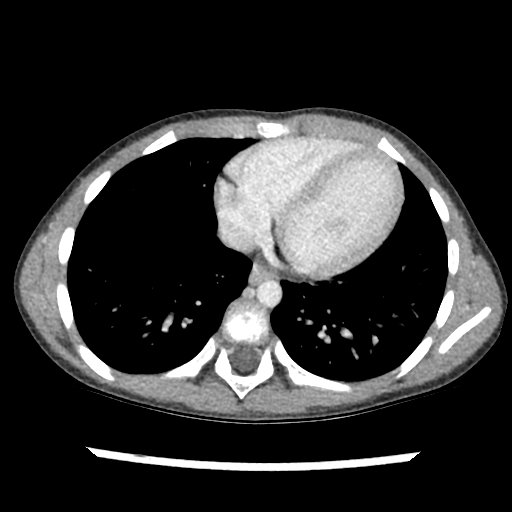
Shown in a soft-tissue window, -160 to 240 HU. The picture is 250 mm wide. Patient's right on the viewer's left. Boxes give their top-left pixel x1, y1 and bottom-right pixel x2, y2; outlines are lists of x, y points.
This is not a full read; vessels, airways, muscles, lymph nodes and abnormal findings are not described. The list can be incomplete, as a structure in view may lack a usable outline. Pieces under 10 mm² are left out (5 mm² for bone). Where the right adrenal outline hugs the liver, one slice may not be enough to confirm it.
Axial CT, 4 y, female, contrast-enhanced.
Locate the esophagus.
At x1=248 y1=263 x2=275 y2=287.
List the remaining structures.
- Vertebral canal: outline [244, 342, 252, 344, 258, 350, 259, 353, 259, 360, 257, 364, 248, 371, 242, 371, 235, 368, 230, 360, 230, 352, 232, 348, 236, 344]
- Right lung: outline [189, 138, 250, 141, 222, 165, 213, 182, 211, 200, 216, 221, 215, 236, 224, 246, 248, 259, 251, 266, 244, 287, 227, 304, 217, 328, 190, 359, 162, 371, 123, 371, 101, 359, 78, 329, 68, 289, 68, 263, 76, 230, 92, 201, 117, 172, 139, 158] with a hole [171, 309, 176, 312, 174, 322, 170, 331, 163, 334, 159, 326] with a hole [183, 316, 194, 320, 185, 329, 179, 324]
- Left lung: outline [402, 167, 427, 192, 445, 235, 447, 275, 435, 316, 414, 349, 398, 365, 383, 373, 362, 379, 314, 373, 290, 356, 272, 327, 270, 316, 284, 294, 282, 282, 311, 286, 330, 284, 372, 255, 391, 234, 402, 211, 406, 199] with a hole [323, 324, 328, 327, 332, 339, 329, 344, 316, 335] with a hole [340, 326, 352, 332, 351, 340, 340, 335]
- Heart: outline [287, 135, 323, 136, 369, 144, 386, 153, 401, 174, 403, 205, 388, 235, 359, 263, 325, 279, 289, 277, 226, 245, 218, 232, 214, 186, 222, 168, 249, 146]
- Bone: outline [60, 284, 62, 284, 66, 288, 71, 306, 72, 321, 69, 327, 65, 325, 60, 315, 57, 304, 57, 287]; x1=58 y1=228 x2=73 y2=263; outline [80, 346, 87, 348, 103, 362, 108, 367, 109, 373, 113, 379, 106, 379, 95, 372, 84, 361, 81, 356, 79, 351]; x1=84 y1=171 x2=109 y2=203; x1=143 y1=131 x2=175 y2=153; outline [210, 339, 212, 339, 214, 342, 213, 354, 200, 367, 196, 374, 192, 376, 188, 375, 180, 377, 168, 377, 166, 375, 172, 370, 192, 360, 205, 347]; outline [223, 349, 226, 352, 226, 356, 231, 369, 230, 371, 233, 375, 241, 377, 255, 375, 257, 373, 262, 356, 266, 350, 269, 350, 273, 371, 270, 376, 255, 385, 241, 398, 216, 371, 215, 364]; outline [252, 310, 254, 313, 261, 314, 261, 317, 264, 320, 265, 330, 259, 335, 259, 337, 256, 340, 237, 340, 233, 338, 226, 328, 226, 323, 234, 314, 242, 314, 247, 311, 250, 312]; x1=258 y1=122 x2=288 y2=137; outline [278, 342, 280, 342, 288, 356, 302, 369, 321, 378, 344, 384, 349, 389, 341, 391, 295, 383, 290, 377, 287, 367, 278, 359, 275, 353, 275, 347]; x1=377 y1=138 x2=404 y2=162; outline [427, 337, 430, 337, 432, 341, 423, 357, 411, 369, 403, 375, 398, 376, 401, 371, 402, 364]; x1=430 y1=188 x2=448 y2=221; x1=436 y1=291 x2=453 y2=327; outline [485, 307, 488, 307, 490, 309, 488, 314, 465, 332, 445, 352, 441, 353, 439, 351, 439, 347, 449, 335]; x1=448 y1=239 x2=459 y2=273
- Body surface (skin): outline [309, 107, 350, 110, 391, 125, 426, 153, 457, 192, 489, 248, 508, 294, 501, 325, 492, 345, 469, 370, 427, 395, 364, 413, 293, 423, 231, 423, 165, 413, 113, 399, 69, 375, 45, 353, 20, 314, 14, 293, 14, 277, 24, 246, 35, 227, 81, 170, 127, 135, 178, 114, 223, 108, 282, 111]